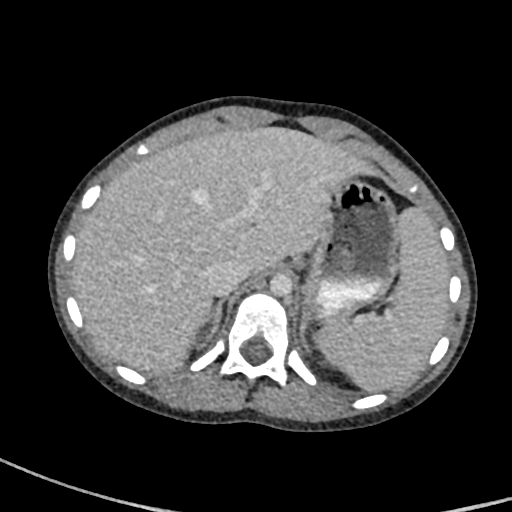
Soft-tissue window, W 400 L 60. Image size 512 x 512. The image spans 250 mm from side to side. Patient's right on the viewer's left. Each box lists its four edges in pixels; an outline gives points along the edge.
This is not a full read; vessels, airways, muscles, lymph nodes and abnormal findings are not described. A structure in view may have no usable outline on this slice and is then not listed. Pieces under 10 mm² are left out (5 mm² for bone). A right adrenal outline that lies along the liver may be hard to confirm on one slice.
Axial CT image, female aged 5, contrast given.
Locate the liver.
Outline (262, 127) (286, 128) (314, 136) (354, 157) (375, 173) (346, 175) (333, 183) (327, 192) (321, 231) (311, 247) (289, 253) (279, 261) (258, 269) (238, 261) (225, 261) (215, 266) (208, 275) (211, 307) (198, 322) (189, 351) (178, 366) (146, 370) (103, 352) (93, 341) (80, 310) (73, 286) (72, 265) (84, 221) (106, 186) (134, 163) (172, 146) (213, 134).
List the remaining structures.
- Spinal canal: left=242, top=338, right=269, bottom=362
- Spleen: outline (411, 207) (425, 213) (445, 252) (448, 273) (445, 317) (427, 359) (412, 377) (393, 386) (370, 391) (334, 365) (319, 349) (314, 335) (322, 326) (335, 322) (383, 321) (393, 317) (392, 294) (399, 281) (401, 253) (398, 221) (401, 212)
- Stomach: outline (343, 178) (365, 182) (379, 189) (392, 202) (397, 229) (394, 269) (387, 289) (379, 297) (339, 320) (325, 322) (314, 317) (308, 309) (303, 285) (322, 241) (328, 195)
- Right adrenal gland: outline (221, 299) (223, 300) (220, 306) (221, 313) (219, 323) (208, 343) (202, 348) (196, 350) (196, 346) (202, 342) (211, 331) (214, 319) (211, 318) (202, 327) (199, 327) (199, 324) (213, 310) (217, 302)
- Left adrenal gland: left=300, top=307, right=313, bottom=354
- Bones: left=64, top=236, right=75, bottom=258; left=68, top=299, right=81, bottom=325; left=82, top=187, right=99, bottom=207; left=118, top=367, right=143, bottom=383; left=192, top=342, right=223, bottom=370; outline (255, 294) (269, 296) (283, 309) (287, 335) (286, 354) (296, 352) (313, 376) (315, 380) (313, 383) (307, 382) (286, 360) (283, 366) (285, 371) (283, 383) (265, 374) (250, 377) (241, 371) (232, 373) (222, 371) (228, 357) (229, 335) (238, 309) (244, 300) with a hole (259, 329) (274, 351) (266, 362) (252, 366) (240, 355) (238, 348) (244, 340); left=355, top=394, right=384, bottom=407; left=430, top=338, right=447, bottom=363; left=440, top=228, right=453, bottom=249; left=450, top=278, right=459, bottom=300
- Skin surface: outline (224, 96) (313, 102) (353, 112) (397, 141) (426, 171) (452, 207) (467, 238) (475, 267) (475, 318) (455, 367) (442, 384) (415, 407) (374, 425) (340, 431) (288, 431) (254, 423) (181, 421) (148, 411) (117, 396) (87, 371) (70, 348) (54, 313) (47, 270) (54, 227) (68, 198) (103, 157) (143, 127) (185, 106)